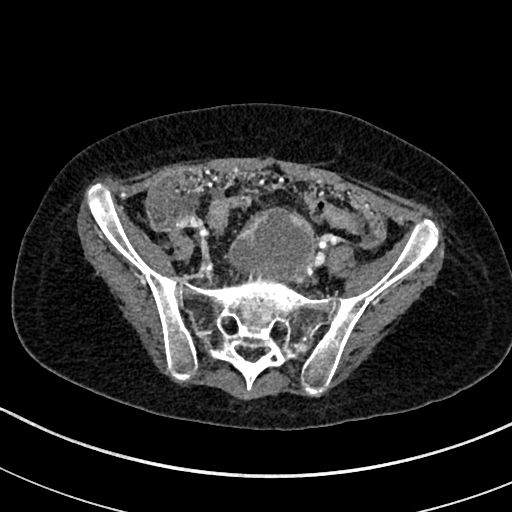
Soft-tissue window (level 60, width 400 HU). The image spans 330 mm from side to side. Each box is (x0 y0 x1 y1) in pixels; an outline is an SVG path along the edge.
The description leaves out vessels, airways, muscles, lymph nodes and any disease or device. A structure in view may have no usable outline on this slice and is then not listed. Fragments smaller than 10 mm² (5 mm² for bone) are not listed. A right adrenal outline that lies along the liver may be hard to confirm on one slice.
Transverse CT slice, female, 11 years old, contrast given.
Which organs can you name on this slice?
Large intestine and uterus and cervix.
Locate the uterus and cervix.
Outline M271 207H282L295 212L309 223L315 234L317 247L313 261L302 276L293 280L246 275L236 269L228 257L230 247L249 218L256 212Z.
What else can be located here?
Large intestine: outline M236 195H248L251 197L252 203L249 207L232 208L227 214V225L224 235L217 236L213 233L206 220L208 208L210 204L215 200Z; outline M318 198H323L330 204L340 207L351 213L355 217L359 225L360 233H349L342 227H330L329 223L325 219L322 222L315 221L310 216L309 209L311 203Z
Bones: outline M97 184L109 190L119 222L134 251L150 269L175 282L174 295L179 315L191 338L199 364L197 370L187 379L176 380L166 372L168 359L162 324L145 274L107 238L90 209L88 193Z; outline M184 278L190 285L203 290L238 287L259 279L281 284L310 300H330L333 309L329 321L319 329L308 350L296 359L265 367L248 389L246 378L239 369L230 361L212 355L202 344L189 318L188 312L192 311L195 322L204 329L212 322L217 324L224 304L213 295L191 289L184 283L180 288Z with a hole M239 344L263 345L267 352L255 362H250L236 353L234 348Z; outline M424 220L431 221L437 230L434 248L413 269L369 301L346 340L325 391L320 395H310L300 383L301 374L307 360L337 315L340 300L358 296L380 281L397 261L415 227Z
Skin surface: outline M252 102L322 108L365 120L433 156L472 192L489 217L511 268V349L491 373L451 397L412 411L329 427L261 431L191 423L134 409L58 377L30 355L21 343L12 320V283L24 234L59 172L91 144L132 124L174 112Z